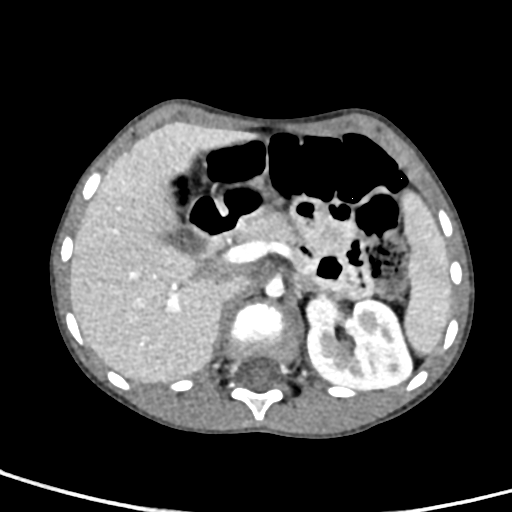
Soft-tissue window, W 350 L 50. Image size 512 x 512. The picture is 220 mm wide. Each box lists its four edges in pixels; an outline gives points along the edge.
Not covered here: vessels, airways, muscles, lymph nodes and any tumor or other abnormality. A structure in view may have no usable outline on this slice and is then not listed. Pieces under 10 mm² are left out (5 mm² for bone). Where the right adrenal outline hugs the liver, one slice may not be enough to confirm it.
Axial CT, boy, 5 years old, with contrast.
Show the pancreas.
At left=235, top=212, right=296, bottom=245.
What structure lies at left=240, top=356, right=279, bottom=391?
Spinal canal.
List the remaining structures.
- Liver: outline (176, 122) (252, 135) (196, 151) (187, 168) (168, 182) (175, 224) (163, 229) (157, 239) (186, 258) (198, 278) (213, 280) (219, 286) (221, 309) (211, 356) (203, 367) (178, 379) (143, 382) (110, 367) (84, 337) (71, 294) (72, 259) (82, 218) (112, 165) (131, 146)
- Gallbladder: left=159, top=226, right=212, bottom=258
- Spleen: outline (405, 192) (418, 196) (430, 211) (443, 241) (450, 277) (451, 295) (443, 331) (434, 348) (424, 356) (415, 352) (405, 329) (411, 294) (411, 247) (405, 234) (401, 200)
- Stomach: left=219, top=184, right=267, bottom=223
- Duodenum: outline (203, 193) (212, 194) (216, 198) (224, 215) (232, 222) (242, 225) (238, 230) (225, 239) (224, 250) (219, 256) (212, 260) (209, 260) (208, 256) (214, 250) (214, 241) (208, 235) (186, 222) (188, 210) (192, 202)
- Small intestine: outline (296, 199) (322, 204) (338, 201) (353, 207) (352, 218) (361, 238) (367, 280) (372, 292) (370, 295) (353, 301) (345, 299) (320, 287) (304, 271) (297, 259) (299, 233) (289, 214) (290, 204)
- Large intestine: outline (277, 131) (361, 132) (377, 142) (403, 167) (410, 182) (398, 194) (398, 231) (409, 246) (409, 285) (404, 296) (390, 301) (371, 287) (364, 240) (354, 220) (355, 206) (352, 203) (339, 199) (322, 202) (304, 197) (284, 200) (262, 183) (243, 182) (227, 184) (214, 191) (200, 191) (184, 209) (175, 207) (173, 181) (177, 176) (186, 174) (201, 153)
- Left kidney: outline (319, 296) (333, 301) (347, 316) (361, 300) (373, 300) (388, 307) (397, 320) (411, 358) (409, 375) (396, 385) (378, 389) (354, 389) (326, 379) (314, 367) (307, 347) (310, 323) (306, 310) (308, 303)
- Bones: left=61, top=238, right=72, bottom=260; left=66, top=314, right=81, bottom=342; left=83, top=174, right=99, bottom=198; left=108, top=372, right=128, bottom=389; left=172, top=380, right=191, bottom=390; outline (237, 388) (244, 388) (257, 394) (262, 394) (275, 389) (280, 391) (281, 398) (277, 401) (272, 402) (264, 412) (262, 418) (257, 419) (252, 410) (244, 401) (236, 399) (232, 396) (233, 391); left=233, top=304, right=281, bottom=340; left=329, top=386, right=353, bottom=397; left=408, top=372, right=426, bottom=389; left=439, top=211, right=451, bottom=235; left=444, top=321, right=457, bottom=347; left=450, top=262, right=461, bottom=283
- Skin surface: outline (168, 100) (192, 100) (275, 120) (361, 109) (384, 117) (406, 135) (449, 195) (461, 221) (473, 267) (474, 303) (469, 333) (457, 362) (434, 391) (400, 415) (359, 433) (310, 439) (265, 433) (202, 434) (175, 429) (133, 411) (89, 379) (66, 347) (54, 314) (49, 281) (52, 241) (68, 198) (92, 160) (134, 117)